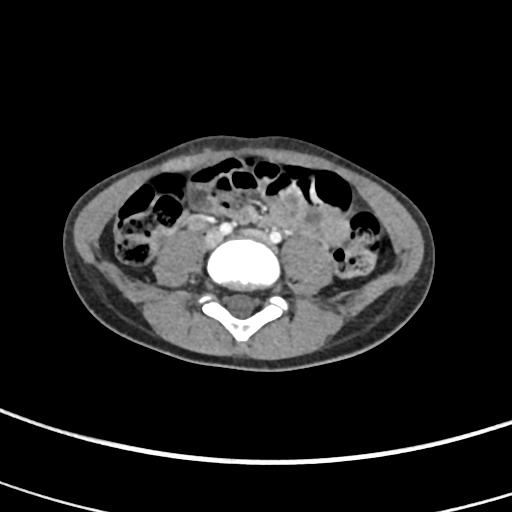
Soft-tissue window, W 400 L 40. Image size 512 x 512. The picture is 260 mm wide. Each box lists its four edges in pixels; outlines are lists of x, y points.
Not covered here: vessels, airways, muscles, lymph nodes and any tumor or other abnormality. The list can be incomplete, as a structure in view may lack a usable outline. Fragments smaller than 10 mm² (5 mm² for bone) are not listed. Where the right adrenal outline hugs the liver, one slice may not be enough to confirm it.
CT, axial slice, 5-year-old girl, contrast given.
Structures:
Large bowel: outline (168, 171) (182, 172) (187, 179) (183, 218) (160, 242) (150, 262) (138, 267) (127, 265) (116, 256) (116, 213) (138, 186) (152, 176); left=332, top=211, right=381, bottom=279
Small bowel: outline (234, 154) (323, 168) (342, 175) (350, 183) (355, 196) (355, 209) (347, 221) (345, 240) (332, 247) (324, 241) (290, 231) (260, 226) (270, 208) (258, 193) (251, 191) (238, 194) (232, 206) (235, 209) (245, 205) (253, 208) (258, 214) (255, 223) (243, 224) (231, 217) (210, 214) (205, 230) (183, 229) (189, 172)
Bone: outline (275, 296) (281, 298) (285, 302) (286, 307) (278, 317) (263, 324) (243, 341) (238, 340) (219, 320) (208, 315) (202, 309) (205, 304) (215, 302) (224, 308) (233, 317) (239, 320) (244, 320) (250, 318) (268, 306) (271, 303) (271, 298); outline (229, 241) (249, 241) (269, 249) (277, 260) (279, 267) (277, 277) (269, 284) (242, 283) (240, 281) (218, 282) (214, 280) (208, 271) (208, 261) (219, 246)
Body surface (skin): outline (216, 135) (287, 136) (304, 140) (375, 174) (410, 199) (427, 222) (434, 249) (429, 288) (410, 319) (381, 343) (352, 357) (301, 369) (262, 372) (178, 359) (126, 339) (94, 317) (76, 293) (64, 259) (64, 227) (75, 203) (91, 187) (121, 170) (188, 140)